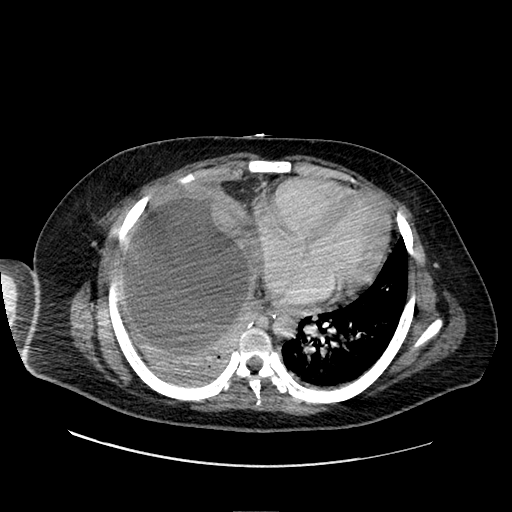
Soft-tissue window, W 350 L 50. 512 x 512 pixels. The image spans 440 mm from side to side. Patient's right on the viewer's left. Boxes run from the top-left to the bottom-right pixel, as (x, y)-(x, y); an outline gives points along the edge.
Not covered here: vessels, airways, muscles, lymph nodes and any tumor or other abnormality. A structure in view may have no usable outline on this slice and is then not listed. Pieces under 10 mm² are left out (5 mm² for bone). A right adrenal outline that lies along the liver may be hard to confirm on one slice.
Axial CT image, male aged 15, IV and oral contrast given.
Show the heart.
Outline (291, 175) (316, 177) (369, 192) (384, 204) (391, 219) (384, 257) (370, 280) (358, 287) (342, 285) (330, 301) (306, 309) (281, 307) (268, 299) (262, 252) (252, 212) (254, 200) (266, 187); area 106.2 cm².
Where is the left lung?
Outline (400, 238) (407, 252) (405, 303) (393, 334) (378, 358) (355, 378) (328, 385) (306, 381) (289, 369) (284, 363) (282, 346) (296, 337) (304, 320) (306, 322) (301, 329) (305, 341) (301, 350) (309, 360) (315, 352) (323, 358) (354, 338) (340, 332) (330, 320) (319, 324) (319, 316) (346, 306) (365, 291) (374, 282); area 54.8 cm².
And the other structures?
- Liver: outline (186, 191) (215, 197) (240, 220) (255, 251) (256, 282) (249, 312) (230, 352) (209, 369) (173, 372) (153, 367) (140, 356) (122, 310) (118, 276) (124, 240) (131, 227) (156, 199); area 148.1 cm²
- Vertebral canal: outline (252, 357) (258, 357) (262, 361) (262, 364) (258, 369) (252, 369) (248, 366) (247, 361)
- Esophagus: outline (271, 306) (281, 309) (281, 315) (274, 319) (269, 319) (266, 316) (265, 311) (268, 307); area 1.4 cm²
- Bone: outline (114, 284) (116, 309) (134, 351) (158, 379) (183, 388) (203, 387) (214, 381) (226, 368) (234, 352) (258, 350) (266, 351) (269, 355) (276, 353) (285, 370) (302, 387) (317, 391) (341, 389) (357, 381) (375, 365) (394, 336) (407, 304) (412, 298) (414, 302) (408, 330) (390, 362) (367, 387) (347, 399) (309, 402) (295, 398) (287, 388) (282, 392) (270, 375) (259, 374) (263, 360) (253, 354) (245, 362) (249, 375) (242, 376) (234, 371) (227, 381) (227, 388) (196, 400) (160, 393) (148, 385) (131, 366) (122, 351) (110, 317) (109, 296); outline (146, 197) (147, 200) (142, 212) (126, 232) (124, 238) (120, 239) (118, 232) (128, 212) (136, 203); (182, 175)-(193, 182); (242, 333)-(246, 337); outline (255, 161) (265, 161) (272, 163) (287, 162) (289, 163) (289, 170) (283, 172) (252, 171) (249, 167) (250, 163); (250, 379)-(260, 398); (266, 337)-(268, 341); outline (398, 213) (405, 219) (411, 230) (411, 248) (413, 252) (412, 253) (407, 249) (404, 238) (400, 232) (397, 221); outline (437, 320) (439, 320) (441, 323) (437, 331) (423, 342) (416, 345) (417, 341) (424, 332)
- Body surface (skin): outline (254, 134) (335, 140) (363, 146) (398, 161) (428, 185) (459, 233) (483, 280) (495, 313) (495, 344) (483, 372) (474, 383) (361, 427) (237, 433) (168, 425) (124, 415) (40, 379) (27, 369) (16, 345) (1, 293) (1, 258) (28, 261) (44, 224) (68, 191) (99, 164) (123, 150) (171, 138)